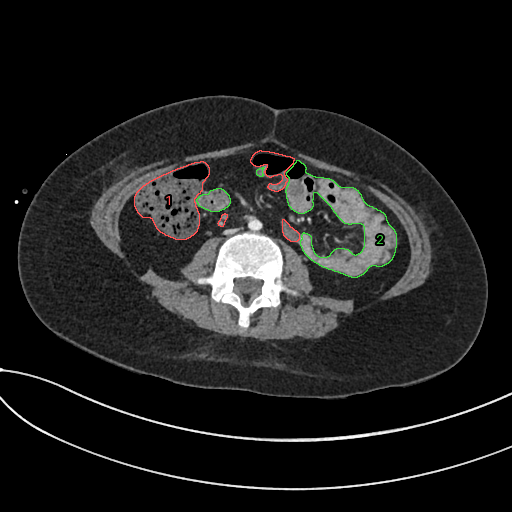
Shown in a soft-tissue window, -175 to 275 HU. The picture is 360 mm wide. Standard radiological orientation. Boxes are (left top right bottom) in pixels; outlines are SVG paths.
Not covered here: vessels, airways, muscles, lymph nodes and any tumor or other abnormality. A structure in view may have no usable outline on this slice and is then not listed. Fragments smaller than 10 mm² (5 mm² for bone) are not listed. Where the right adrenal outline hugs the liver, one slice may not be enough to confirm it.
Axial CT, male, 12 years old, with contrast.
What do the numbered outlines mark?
1: large intestine
2: small intestine
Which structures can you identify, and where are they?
[{"structure": "large intestine", "location": ["outline M200 161L208 165L209 174L202 183V190L194 199L199 213V225L197 231L190 237L175 239L160 232L151 218L142 217L137 212L134 196L149 181L177 168Z", "(217 213 227 226)", "outline M259 150L274 152L294 158L293 163L284 172L287 181L282 189L274 191L267 187L269 183H278L282 179V176L280 174L269 177L264 172L267 166L266 164L255 166L250 162L252 155Z", "outline M282 219H284L291 227L299 233V239L297 241H290L283 235Z"]},
{"structure": "small intestine", "location": ["outline M216 188L223 189L229 195V205L219 211H210L199 206L196 199L200 195L207 194L210 190Z", "(256 167 264 176)", "outline M296 160L303 163L305 171L313 176L329 178L341 187L355 188L368 205L385 214L396 233L395 252L388 263L372 265L363 274L351 277L319 265L304 253L300 245L303 232L311 236L313 250L320 257L328 256L336 248L348 249L355 255L364 246V227L360 223H344L316 192L313 193L310 210L298 213L291 209L285 192L289 181L286 172Z"]},
{"structure": "bones", "location": ["outline M245 233L264 236L278 247L282 262L279 276L281 284L293 290V293L280 291L277 305L262 306L251 312L247 317L246 327L239 324L240 312L235 306L220 299L215 300L212 296V285L206 281H199L210 278L214 274L220 249L226 241Z with a hole M246 275L264 281L261 295L248 308H244L239 303V298L232 292V280Z"]},
{"structure": "skin surface", "location": ["outline M204 96H236L275 108H310L341 114L383 134L430 172L467 223L481 254L487 280V301L479 331L467 352L451 368L413 385L388 387L339 399L185 387L129 371L96 357L60 338L39 319L26 298L18 269L20 231L32 194L61 162L107 130L155 108Z"]}]